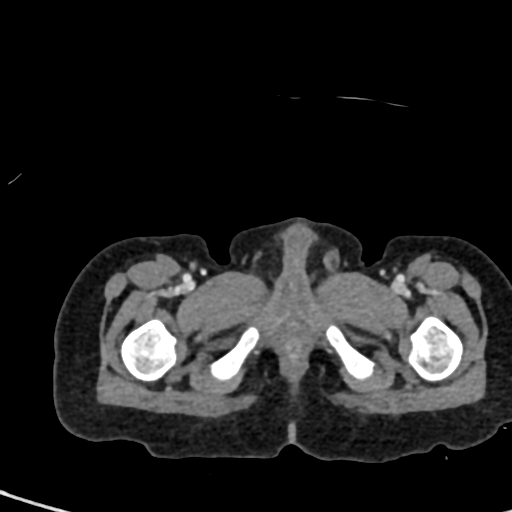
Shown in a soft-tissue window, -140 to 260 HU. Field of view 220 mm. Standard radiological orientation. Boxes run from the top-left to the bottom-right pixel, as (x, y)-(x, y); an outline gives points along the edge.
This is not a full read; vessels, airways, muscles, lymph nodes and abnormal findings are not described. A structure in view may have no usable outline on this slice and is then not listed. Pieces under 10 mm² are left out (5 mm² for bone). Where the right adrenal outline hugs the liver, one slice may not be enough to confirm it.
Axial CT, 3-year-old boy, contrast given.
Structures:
Upper right femur at outline (155, 319) (163, 324) (175, 340) (175, 362) (158, 378) (145, 380) (136, 377) (129, 371) (122, 359) (121, 350) (124, 340) (130, 333). The upper left femur is at outline (429, 317) (436, 318) (447, 326) (456, 334) (462, 346) (461, 355) (454, 370) (447, 376) (434, 380) (424, 378) (410, 363) (412, 350) (411, 336) (422, 322). Remaining bones at outline (252, 328) (257, 332) (256, 341) (244, 357) (237, 371) (226, 379) (220, 379) (215, 376) (212, 372) (213, 364) (230, 352) (237, 345) (243, 335); outline (331, 327) (335, 327) (352, 348) (371, 362) (371, 372) (366, 377) (358, 378) (347, 369) (341, 356) (328, 338) (327, 331). Body surface (skin): outline (293, 218) (337, 226) (351, 234) (369, 252) (377, 252) (393, 240) (408, 235) (458, 238) (481, 250) (510, 275) (510, 427) (464, 449) (440, 449) (384, 463) (355, 463) (323, 460) (296, 450) (260, 459) (165, 459) (131, 443) (81, 438) (62, 424) (54, 406) (52, 389) (55, 327) (72, 283) (94, 256) (121, 240) (173, 234) (194, 236) (220, 251) (250, 228).